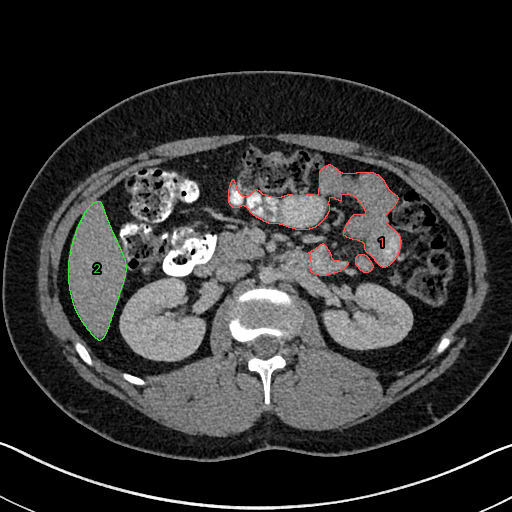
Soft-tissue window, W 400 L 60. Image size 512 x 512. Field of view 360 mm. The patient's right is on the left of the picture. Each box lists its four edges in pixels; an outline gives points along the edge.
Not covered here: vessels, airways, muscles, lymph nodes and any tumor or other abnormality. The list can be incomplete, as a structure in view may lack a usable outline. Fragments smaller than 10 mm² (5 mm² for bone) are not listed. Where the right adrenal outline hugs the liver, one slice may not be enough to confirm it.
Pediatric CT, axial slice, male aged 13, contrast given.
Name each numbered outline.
1: small intestine
2: liver
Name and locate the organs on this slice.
- Liver: outline (96, 201) (100, 201) (103, 206) (126, 264) (125, 277) (109, 326) (100, 340) (90, 333) (78, 316) (68, 283) (68, 260) (76, 229) (86, 209)
- Large intestine: outline (147, 166) (174, 170) (200, 186) (200, 194) (194, 203) (179, 200) (169, 217) (157, 224) (163, 230) (194, 220) (214, 226) (216, 242) (212, 254) (205, 263) (196, 263) (186, 275) (169, 275) (161, 268) (149, 276) (128, 270) (119, 228) (133, 216) (128, 209) (131, 196) (123, 182) (128, 174); outline (248, 143) (255, 144) (264, 153) (278, 149) (286, 156) (289, 156) (295, 149) (314, 150) (323, 155) (324, 163) (311, 174) (310, 187) (306, 193) (295, 193) (288, 189) (281, 195) (274, 195) (255, 187) (249, 193) (244, 194) (238, 187) (236, 172) (241, 151); outline (409, 188) (418, 192) (430, 205) (444, 222) (449, 233) (454, 272) (452, 280) (447, 284) (449, 300) (443, 306) (429, 305) (404, 289) (411, 268) (424, 267) (429, 256) (428, 246) (418, 233) (402, 233) (387, 220) (387, 215)
- Right kidney: outline (161, 278) (179, 279) (186, 288) (182, 299) (167, 310) (169, 319) (175, 321) (184, 315) (190, 315) (202, 318) (206, 323) (204, 336) (197, 349) (178, 361) (152, 360) (137, 354) (120, 331) (120, 316) (130, 297) (142, 287)
- Duodenum: outline (217, 251) (226, 253) (229, 257) (228, 259) (211, 275) (207, 277) (199, 277) (195, 275) (193, 270) (194, 267) (198, 264) (206, 264); outline (290, 249) (300, 250) (307, 255) (309, 260) (309, 267) (307, 269) (301, 268) (291, 259) (286, 259) (278, 262) (273, 261) (269, 258) (271, 254) (281, 253)
- Pancreas: left=217, top=232, right=265, bottom=261
- Small intestine: outline (328, 164) (343, 173) (378, 174) (397, 195) (395, 205) (385, 215) (385, 221) (401, 240) (399, 252) (389, 265) (380, 266) (365, 251) (361, 241) (343, 235) (350, 217) (365, 213) (352, 195) (342, 194) (340, 201) (330, 197) (327, 215) (309, 229) (268, 223) (245, 206) (232, 207) (228, 202) (232, 179) (243, 196) (255, 189) (272, 197) (316, 195) (319, 171); outline (322, 243) (327, 247) (331, 254) (331, 257) (334, 260) (347, 261) (348, 264) (340, 271) (326, 275) (319, 275) (311, 272) (309, 270) (311, 262) (308, 252); left=355, top=254, right=373, bottom=272
- Spinal canal: left=254, top=334, right=278, bottom=358
- Left kidney: outline (365, 282) (376, 283) (390, 290) (411, 309) (413, 315) (411, 328) (399, 342) (383, 348) (355, 350) (339, 344) (328, 333) (322, 319) (322, 314) (326, 310) (342, 309) (352, 318) (354, 313) (359, 311) (370, 317) (372, 315) (377, 319) (379, 317) (374, 309) (364, 308) (355, 300) (356, 288)
- Skeleton: left=76, top=344, right=91, bottom=363; left=124, top=374, right=143, bottom=384; outline (236, 319) (239, 324) (246, 329) (271, 328) (280, 331) (281, 334) (278, 336) (273, 334) (261, 333) (250, 340) (240, 341) (232, 335) (229, 325) (233, 320); left=239, top=288, right=289, bottom=303; outline (276, 355) (279, 355) (285, 361) (285, 364) (283, 367) (276, 368) (271, 372) (269, 380) (269, 402) (266, 403) (262, 377) (257, 371) (249, 369) (248, 362) (253, 358) (268, 360); left=439, top=338, right=449, bottom=350
- Outer skin contour: outline (245, 70) (285, 70) (333, 76) (372, 86) (413, 104) (444, 125) (475, 155) (510, 207) (510, 348) (472, 397) (430, 429) (384, 447) (337, 457) (266, 449) (221, 461) (172, 459) (124, 447) (74, 420) (39, 387) (16, 354) (1, 314) (1, 261) (18, 207) (52, 153) (88, 121) (139, 92) (184, 78)